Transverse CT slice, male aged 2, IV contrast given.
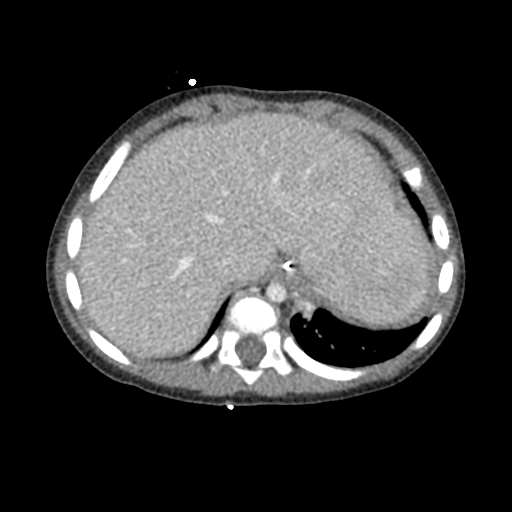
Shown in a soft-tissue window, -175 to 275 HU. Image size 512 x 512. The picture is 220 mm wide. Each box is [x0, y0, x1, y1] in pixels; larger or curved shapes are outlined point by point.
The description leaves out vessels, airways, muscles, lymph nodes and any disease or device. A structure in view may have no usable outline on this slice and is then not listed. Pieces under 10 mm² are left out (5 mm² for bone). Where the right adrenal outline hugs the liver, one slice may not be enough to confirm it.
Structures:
| Organ or tissue | Where |
|---|---|
| Spinal canal | [234, 333, 265, 363] |
| Left lung | outline 320,310 327,312 343,324 368,332 397,332 413,326 421,326 417,334 398,353 382,361 362,365 337,365 316,359 307,353 292,330 292,319 296,315 303,321 301,328 304,330; [409, 195, 423, 216] |
| Esophagus | [271, 254, 298, 280] |
| Liver | outline 247,113 300,116 337,128 370,154 396,202 388,209 355,219 297,251 279,252 274,255 266,273 229,285 216,299 196,339 187,346 156,356 141,356 124,350 95,324 82,298 80,247 93,207 116,177 153,141 187,124 220,122 |
| Spleen | outline 393,209 403,211 417,226 429,254 431,284 427,298 412,315 394,324 374,325 340,311 315,291 302,274 300,255 307,247 349,224 |
| Skeleton | [66, 272, 81, 308]; [67, 218, 82, 257]; outline 90,330 99,334 104,339 115,346 129,363 122,363 110,357 100,349 92,339 89,332; outline 125,143 127,143 129,147 119,169 104,191 96,199 91,201 90,194 98,176 116,151; [193, 335, 217, 360]; outline 226,331 234,331 239,333 239,337 234,344 234,351 240,361 240,363 236,367 248,371 261,370 261,373 253,382 248,383 231,365 220,362 219,354 222,348 222,338; [230, 297, 276, 333]; outline 270,331 275,331 279,335 279,349 286,363 290,367 290,371 286,374 279,373 273,366 261,368 259,366 267,350 266,344 263,340 263,336; outline 288,337 291,338 300,350 316,362 335,369 348,370 353,372 358,371 361,373 356,377 350,379 334,380 319,376 308,371 299,365 284,348 284,341; [404, 167, 421, 186]; [415, 314, 441, 347]; [432, 215, 449, 248]; [438, 261, 453, 292] |
| Outer skin contour | outline 196,85 344,94 390,116 420,146 453,208 463,249 465,277 462,300 453,323 434,351 409,375 376,391 322,403 207,405 163,397 117,381 94,367 66,336 49,298 46,256 54,223 70,188 94,152 128,118 159,98 |